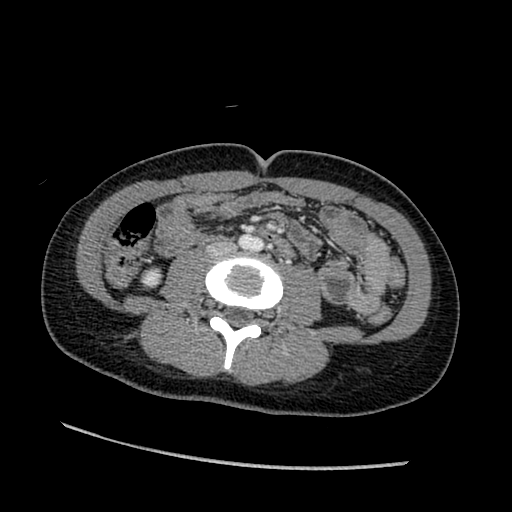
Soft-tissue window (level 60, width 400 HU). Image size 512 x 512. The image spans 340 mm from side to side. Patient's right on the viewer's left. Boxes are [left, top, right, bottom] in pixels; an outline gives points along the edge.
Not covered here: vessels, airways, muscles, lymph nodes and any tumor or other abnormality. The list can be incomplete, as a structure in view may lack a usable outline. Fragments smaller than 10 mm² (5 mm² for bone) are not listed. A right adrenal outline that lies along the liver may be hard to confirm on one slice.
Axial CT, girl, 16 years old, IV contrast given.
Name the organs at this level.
Small intestine, large intestine and right kidney.
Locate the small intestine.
Outline 263,192 280,192 301,198 305,200 305,207 293,209 270,201 224,220 215,219 209,215 197,215 194,221 202,232 227,237 193,245 166,259 154,247 154,235 158,225 156,208 159,205 168,202 191,211 196,208 234,202; outline 268,211 280,212 289,221 294,218 296,219 303,230 311,232 322,240 323,245 318,250 314,261 309,260 295,245 292,248 293,254 291,256 283,256 276,251 276,246 272,241 264,237 257,237 251,233 256,222 262,222 278,235 281,235 286,231 276,220 266,216; outline 329,205 338,206 359,217 388,248 386,293 378,309 367,317 360,316 345,304 332,303 322,291 320,270 328,262 343,257 349,262 347,271 356,274 361,268 360,261 324,231 320,212.
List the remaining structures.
- Large intestine: outline 144,202 153,202 156,214 147,258 132,278 128,288 117,289 110,286 104,277 102,261 104,242 108,232 119,218 133,207; [173, 193, 237, 207]; outline 382,303 385,303 389,306 392,315 385,322 380,325 374,326 367,320 381,309; [388, 255, 405, 288]
- Right kidney: [140, 267, 161, 287]
- Skeleton: outline 235,257 265,264 279,276 283,289 280,299 275,304 271,307 254,309 228,305 211,295 205,283 207,273 218,262; outline 215,316 220,317 224,320 234,331 252,324 255,324 260,328 260,333 257,337 251,338 248,336 244,338 236,346 231,364 228,369 224,367 227,346 225,338 219,331 215,330 210,325 210,320
- Outer skin contour: outline 216,142 240,144 266,157 285,150 310,150 346,158 389,180 416,206 445,249 459,298 459,321 453,352 443,375 428,392 404,405 359,417 269,415 207,401 168,399 145,393 83,365 54,342 44,322 40,290 48,244 65,213 101,182 127,166 178,148